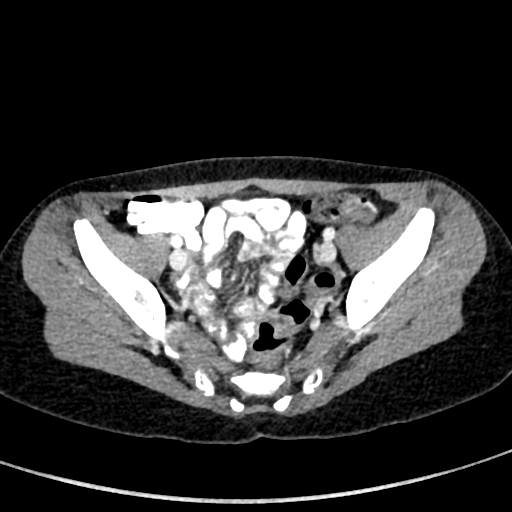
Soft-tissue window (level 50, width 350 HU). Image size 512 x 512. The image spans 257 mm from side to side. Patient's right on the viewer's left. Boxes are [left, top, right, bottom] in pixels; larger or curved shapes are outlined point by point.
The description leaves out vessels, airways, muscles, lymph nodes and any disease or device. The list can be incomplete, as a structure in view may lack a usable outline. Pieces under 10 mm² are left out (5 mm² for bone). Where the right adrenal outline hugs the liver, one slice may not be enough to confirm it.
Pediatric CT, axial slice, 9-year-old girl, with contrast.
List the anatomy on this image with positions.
Small intestine: outline 141,193 198,198 213,204 223,199 275,197 290,202 305,215 305,241 285,263 274,289 273,301 255,320 253,335 247,342 242,361 233,362 216,345 181,302 170,282 169,274 180,272 187,262 183,236 173,231 139,233 126,221 130,198. Large intestine at outline 298,252 307,260 311,274 320,270 330,271 337,279 337,288 315,304 309,320 287,344 279,365 275,368 259,367 245,360 248,344 254,336 258,318 275,300 275,290 285,266; [300, 191, 378, 224]. The bones are at outline 82,219 89,222 106,247 121,262 145,278 156,289 164,305 164,327 169,330 165,334 164,342 143,330 92,275 80,253 74,231 74,223; [165, 345, 178, 357]; [195, 371, 213, 395]; [230, 399, 243, 411]; [231, 372, 284, 393]; [274, 396, 290, 410]; [304, 369, 322, 393]; outline 421,208 430,209 434,216 429,242 422,260 370,320 359,329 352,329 348,326 346,310 346,299 352,280 399,238. Skin surface at outline 253,155 315,156 417,168 446,176 474,195 510,234 510,379 457,409 359,437 333,441 263,440 232,447 205,447 163,439 142,440 109,435 63,423 1,400 1,243 42,199 56,189 84,178 186,160.